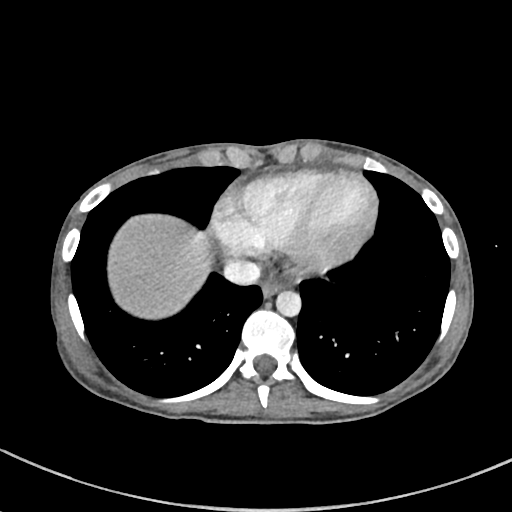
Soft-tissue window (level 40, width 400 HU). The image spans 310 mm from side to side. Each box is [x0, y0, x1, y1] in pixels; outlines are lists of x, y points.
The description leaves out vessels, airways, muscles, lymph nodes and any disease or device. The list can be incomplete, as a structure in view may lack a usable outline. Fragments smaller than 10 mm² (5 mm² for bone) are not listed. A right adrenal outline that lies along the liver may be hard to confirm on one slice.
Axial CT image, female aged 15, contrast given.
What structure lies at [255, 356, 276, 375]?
Vertebral canal.
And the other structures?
Right lung: outline 217,166 234,168 238,173 213,202 203,226 199,227 173,213 142,211 128,215 107,244 107,290 113,303 136,320 161,322 181,314 212,273 235,286 256,286 261,292 261,302 241,326 239,341 229,364 212,381 180,395 149,395 121,381 102,362 92,346 72,286 72,261 88,215 115,190 139,178 179,168
Left lung: outline 369,171 400,180 415,191 431,211 449,259 449,285 439,331 423,360 392,387 372,395 354,395 319,383 304,368 298,352 296,330 302,309 300,284 305,280 332,283 330,272 352,262 376,233 380,198 365,175
Heart: outline 296,163 341,166 361,175 372,187 377,202 371,236 350,259 331,266 323,273 292,282 259,279 239,284 231,281 219,266 210,231 212,213 219,198 244,174
Esophagus: [262, 282, 283, 296]
Liver: outline 141,215 168,216 198,232 209,232 213,266 187,303 163,317 147,318 127,311 115,299 110,285 108,262 112,244 124,224
Bone: [62, 229, 79, 260]; outline 70,295 72,295 75,299 83,324 82,338 78,333 70,315 68,307 68,298; outline 104,184 109,185 109,191 107,194 92,208 87,211 81,211 79,208 84,198 94,189; [149, 168, 159, 173]; outline 258,311 269,311 278,315 287,322 293,332 293,339 288,351 290,358 285,365 292,375 291,378 276,379 272,375 277,369 277,360 268,353 261,353 252,359 255,375 246,377 240,370 245,363 244,358 228,380 212,392 186,401 164,401 190,394 207,386 227,369 237,350 247,351 248,347 242,339 244,325; [258, 385, 269, 407]; outline 294,354 297,355 299,363 306,373 318,384 330,390 343,394 358,397 375,398 377,400 372,403 354,404 331,400 312,393 307,389 300,377 292,369 291,362; [364, 158, 385, 171]; outline 426,189 433,192 440,201 443,209 441,213 436,213 433,211 424,200 422,195 423,191; outline 451,291 454,292 456,300 454,312 447,331 444,336 440,338 442,333 442,318 446,304 446,299; [442, 228, 458, 257]
Body surface (skin): outline 301,138 344,142 387,156 424,179 452,209 469,254 473,314 465,342 446,372 426,389 381,413 327,424 230,424 167,419 110,401 82,386 60,358 50,309 50,275 56,242 64,220 81,196 116,170 159,152 215,142 265,145